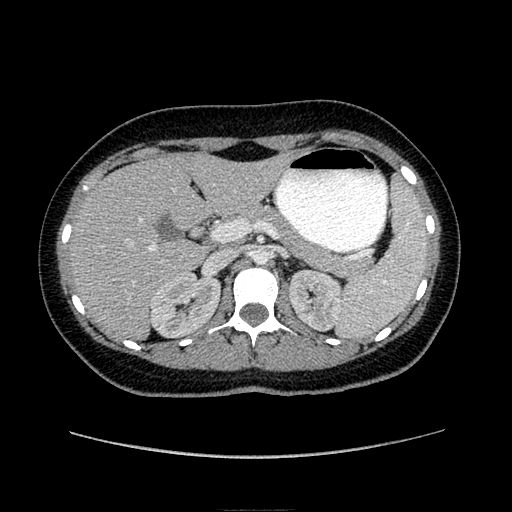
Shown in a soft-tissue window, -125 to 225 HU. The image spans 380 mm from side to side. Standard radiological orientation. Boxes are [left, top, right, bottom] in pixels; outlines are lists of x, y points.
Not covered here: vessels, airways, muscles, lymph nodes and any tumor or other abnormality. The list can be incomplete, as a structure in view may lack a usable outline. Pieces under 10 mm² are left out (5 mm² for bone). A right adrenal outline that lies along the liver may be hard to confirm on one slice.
Axial CT image, girl, 15 years old, with intravenous and oral contrast.
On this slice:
- Spinal canal: [239, 303, 268, 325]
- Liver: outline 196,151 238,162 254,162 284,152 297,152 279,172 265,197 240,208 230,217 206,216 187,231 165,214 155,220 153,229 163,244 191,240 210,249 198,267 177,271 152,291 147,303 149,332 144,339 118,335 91,313 74,279 71,248 80,209 95,185 111,172 141,160
- Gallbladder: [156, 217, 182, 241]
- Spleen: outline 396,172 405,180 422,215 425,253 419,279 406,303 380,329 359,338 338,335 336,325 345,286 369,273 391,245 391,179
- Stomach: outline 330,147 361,151 379,169 386,183 387,209 383,229 374,243 362,249 333,251 308,240 279,212 273,201 274,188 291,160 309,150
- Pancreas: outline 256,205 263,205 274,209 298,235 324,252 337,256 358,256 370,252 373,257 371,265 362,275 346,279 306,263 287,247 271,222 264,219 251,220 243,215 246,209
- Duodenum: outline 203,221 207,222 207,226 201,236 197,239 191,237 189,233
- Right kidney: outline 188,270 199,279 206,277 216,279 220,286 219,300 210,318 195,331 180,337 166,337 160,334 151,323 151,299 154,293 169,279
- Left kidney: outline 300,270 322,272 334,279 340,286 339,313 335,323 325,331 319,331 301,321 290,301 290,282 293,275
- Skeleton: [62, 224, 71, 242]; [72, 295, 84, 313]; [124, 340, 140, 349]; [180, 339, 191, 345]; outline 250,268 267,270 275,278 277,293 273,303 273,315 287,329 279,327 270,332 262,330 257,334 253,343 250,335 246,331 238,330 233,325 220,327 210,332 212,328 223,325 233,316 236,304 234,297 235,279 240,272 with a hole 248,302 259,302 269,312 267,319 255,327 247,324 238,315 240,308; [326, 338, 339, 345]; [375, 327, 390, 340]; [401, 166, 415, 183]; [416, 280, 426, 299]; [425, 216, 434, 232]
- Outer skin contour: outline 296,100 336,100 379,115 418,148 443,182 457,219 461,250 453,300 432,342 403,372 377,383 335,393 274,395 249,392 214,397 153,397 131,393 108,382 64,340 52,322 42,296 38,272 40,232 50,200 61,180 94,143 120,124 142,114 178,106 273,104